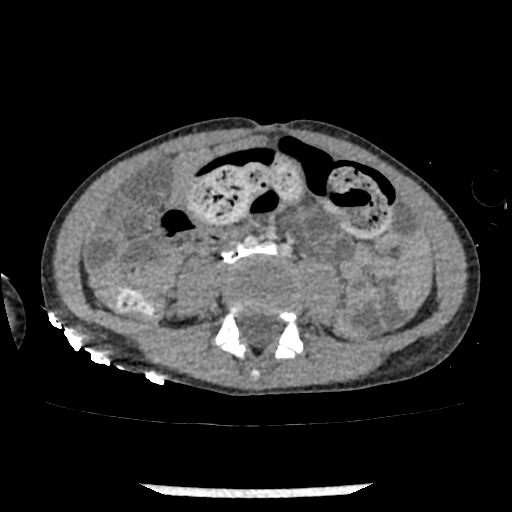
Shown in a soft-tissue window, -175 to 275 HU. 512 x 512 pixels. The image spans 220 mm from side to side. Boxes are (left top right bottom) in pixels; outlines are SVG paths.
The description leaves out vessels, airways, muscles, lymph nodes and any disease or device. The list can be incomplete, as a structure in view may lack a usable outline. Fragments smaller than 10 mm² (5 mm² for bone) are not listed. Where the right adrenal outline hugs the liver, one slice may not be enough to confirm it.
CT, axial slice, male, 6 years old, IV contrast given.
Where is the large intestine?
Outline M168 256L177 257L179 266L167 292L163 314L158 321L139 320L112 310L95 294L90 284L89 277L94 272L111 266H139Z; outline M282 134L299 137L337 156L365 162L387 174L397 191L388 226L374 237H358L304 193L295 204L279 213L236 221V225L250 224L253 227L247 233L221 243L196 244L181 237L164 239L156 233L159 215L171 206L182 207L185 204L186 186L200 164L230 150L270 145Z; outline M340 308L345 312L353 327L364 334L365 337L357 340H349L338 337L334 334L333 321L337 310Z.
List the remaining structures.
Small intestine: outline M251 135H264L267 142L234 147L205 158L194 167L185 182L183 203L164 205L157 211L153 232L170 243L172 250L169 253L136 264H113L91 272L86 270L83 262L85 240L112 192L127 174L152 158L212 148Z; outline M402 198L416 208L423 223L433 263L431 285L408 321L381 333L368 334L357 328L348 315L344 303L346 283L337 268L307 259L283 229L280 219L297 204L311 202L327 212L355 244L366 243L373 247L389 227L396 203Z
Bones: outline M232 308L236 309L233 314V319L238 329L237 338L239 343L245 347V350L241 357L223 349L216 343L215 340L216 336L222 327L223 321L232 311Z; (250 368 259 375); (275 312 302 358)
Skin surface: outline M216 118H243L269 125L321 122L336 126L366 140L414 172L453 209L475 246L479 291L463 336L442 361L408 379L363 389L231 395L170 383L151 373L120 369L83 347L60 324L42 302L40 266L46 238L64 203L93 172L119 154L171 130Z